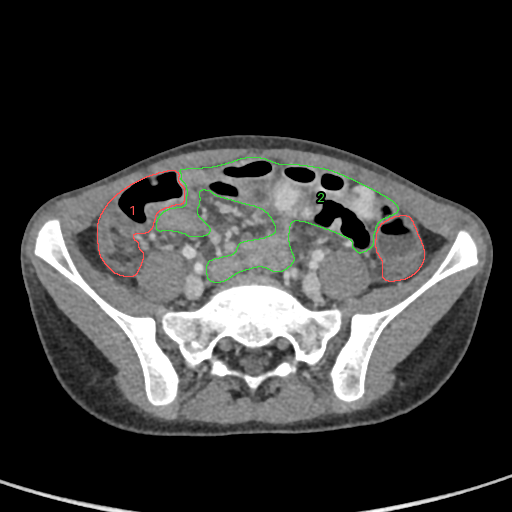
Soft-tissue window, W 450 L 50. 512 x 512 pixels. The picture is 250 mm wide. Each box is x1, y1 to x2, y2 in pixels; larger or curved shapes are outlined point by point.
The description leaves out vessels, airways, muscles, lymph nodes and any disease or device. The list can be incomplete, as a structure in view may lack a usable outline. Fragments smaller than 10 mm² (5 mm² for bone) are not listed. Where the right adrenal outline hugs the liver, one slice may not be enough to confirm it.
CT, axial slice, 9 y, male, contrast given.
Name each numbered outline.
1: large intestine
2: small intestine
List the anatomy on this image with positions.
- Large intestine: outline [167, 170, 175, 170, 179, 174, 178, 180, 184, 188, 183, 203, 160, 210, 148, 232, 133, 235, 143, 252, 137, 273, 133, 276, 114, 273, 104, 263, 98, 250, 97, 223, 100, 214, 107, 203, 130, 184]; outline [399, 215, 409, 216, 413, 221, 423, 245, 424, 259, 419, 269, 411, 276, 405, 279, 388, 281, 382, 277, 382, 261, 375, 247, 376, 232, 381, 223]
- Small intestine: outline [245, 157, 332, 170, 386, 196, 398, 210, 377, 224, 373, 244, 366, 251, 357, 252, 352, 242, 338, 233, 295, 220, 290, 224, 288, 234, 294, 260, 286, 269, 272, 271, 258, 266, 240, 271, 224, 281, 210, 281, 206, 274, 209, 260, 232, 254, 240, 242, 263, 238, 275, 231, 268, 214, 253, 205, 203, 189, 199, 192, 197, 213, 209, 226, 208, 234, 188, 236, 177, 231, 159, 231, 156, 221, 163, 211, 186, 203, 187, 190, 180, 179, 180, 169, 211, 167]
- Bones: outline [51, 220, 59, 222, 65, 247, 75, 269, 100, 298, 126, 315, 150, 317, 155, 322, 155, 342, 171, 363, 178, 379, 175, 397, 169, 403, 155, 405, 148, 399, 140, 359, 131, 340, 116, 321, 76, 283, 35, 253, 38, 233]; outline [253, 284, 280, 289, 310, 311, 337, 310, 340, 313, 339, 329, 327, 340, 319, 359, 312, 364, 297, 360, 293, 344, 281, 335, 259, 346, 249, 346, 225, 335, 215, 343, 209, 358, 191, 365, 180, 345, 164, 330, 163, 317, 169, 312, 194, 312, 224, 290]; x1=212 y1=361 x2=235 y2=376; x1=245 y1=376 x2=264 y2=387; x1=267 y1=363 x2=295 y2=376; outline [461, 231, 466, 232, 475, 244, 477, 263, 440, 279, 395, 315, 384, 326, 371, 351, 365, 371, 363, 393, 351, 401, 340, 399, 334, 391, 331, 372, 350, 337, 352, 317, 356, 314, 382, 312, 417, 291, 438, 270]
- Skin surface: outline [229, 135, 291, 137, 345, 150, 462, 205, 483, 223, 491, 241, 492, 255, 477, 323, 459, 364, 441, 388, 424, 403, 379, 423, 322, 432, 155, 436, 125, 431, 100, 421, 81, 408, 62, 388, 42, 348, 22, 275, 21, 244, 30, 219, 43, 204, 60, 194, 176, 146]